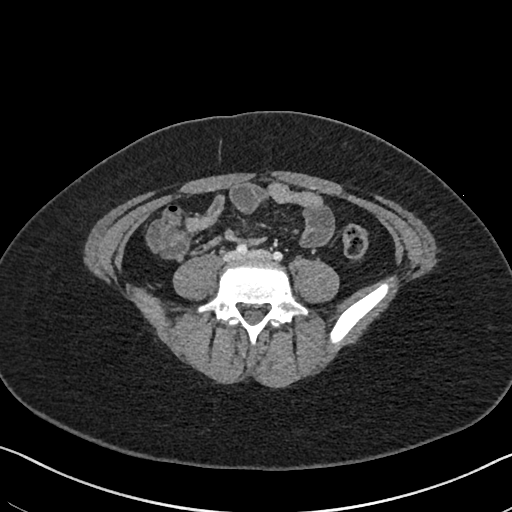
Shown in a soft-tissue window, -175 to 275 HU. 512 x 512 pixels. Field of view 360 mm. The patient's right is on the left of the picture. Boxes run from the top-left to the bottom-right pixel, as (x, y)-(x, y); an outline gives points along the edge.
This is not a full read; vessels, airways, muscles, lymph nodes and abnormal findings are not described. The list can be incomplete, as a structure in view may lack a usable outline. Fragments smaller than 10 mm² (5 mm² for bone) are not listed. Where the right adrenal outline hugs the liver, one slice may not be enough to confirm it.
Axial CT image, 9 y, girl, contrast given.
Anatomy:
| Organ or tissue | Where |
|---|---|
| Large intestine | outline (168, 204) (179, 206) (183, 212) (183, 223) (191, 235) (188, 248) (190, 250) (205, 244) (219, 235) (222, 238) (221, 241) (202, 253) (196, 255) (191, 253) (186, 254) (180, 262) (173, 258) (163, 258) (152, 252) (146, 242) (145, 235) (151, 222) (160, 218) (164, 208); (342, 224)-(369, 259) |
| Small intestine | outline (217, 194) (225, 195) (225, 201) (219, 219) (213, 225) (197, 233) (193, 233) (190, 231) (186, 224) (186, 218) (198, 217) (202, 215); outline (229, 228) (231, 229) (233, 235) (238, 238) (260, 238) (264, 236) (266, 236) (266, 238) (259, 244) (247, 244) (234, 241) (227, 239) (224, 236) (224, 232); outline (242, 181) (250, 182) (262, 188) (273, 182) (282, 182) (286, 183) (291, 191) (315, 192) (333, 214) (335, 221) (333, 237) (328, 243) (319, 247) (301, 247) (299, 243) (305, 229) (304, 209) (292, 202) (278, 203) (270, 196) (263, 199) (250, 214) (239, 211) (230, 201) (229, 190) |
| Bones | outline (241, 266) (282, 272) (287, 279) (293, 300) (307, 312) (292, 315) (289, 321) (279, 321) (277, 325) (269, 319) (253, 343) (248, 331) (239, 320) (231, 324) (229, 322) (234, 317) (226, 320) (218, 318) (213, 308) (200, 311) (200, 307) (210, 303) (218, 295) (220, 280) (224, 273) (229, 268) with a hole (239, 301) (260, 304) (268, 302) (271, 304) (271, 309) (259, 323) (249, 325) (235, 306); outline (383, 284) (387, 285) (387, 291) (384, 296) (362, 316) (340, 340) (333, 342) (330, 334) (340, 316) (353, 304) |
| Skin surface | outline (262, 110) (314, 114) (369, 132) (428, 168) (473, 211) (510, 262) (510, 391) (479, 421) (453, 435) (361, 463) (287, 471) (214, 469) (150, 461) (83, 439) (28, 410) (0, 380) (1, 253) (47, 202) (92, 167) (132, 142) (179, 122) |